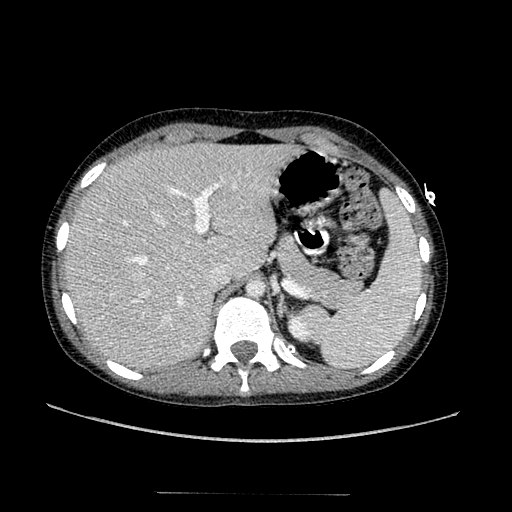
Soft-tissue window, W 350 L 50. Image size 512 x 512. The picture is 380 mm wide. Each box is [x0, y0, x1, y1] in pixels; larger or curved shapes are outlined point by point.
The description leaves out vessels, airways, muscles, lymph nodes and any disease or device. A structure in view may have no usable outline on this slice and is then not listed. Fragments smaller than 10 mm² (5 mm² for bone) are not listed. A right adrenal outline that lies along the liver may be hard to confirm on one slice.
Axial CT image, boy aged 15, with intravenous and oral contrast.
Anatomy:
Spinal canal: [228, 340, 259, 361]
Liver: outline 183,143 296,144 303,147 279,168 269,192 276,233 267,258 258,268 214,294 211,330 203,348 194,356 172,365 150,370 135,369 99,352 78,327 76,310 62,276 68,231 79,196 109,166 131,154
Spleen: outline 382,187 396,196 413,227 421,261 417,305 396,346 367,365 338,369 325,362 299,311 307,304 318,304 332,318 374,280 389,240 388,222 379,196
Stomach: outline 308,149 324,151 339,161 344,172 343,187 335,199 324,207 304,215 289,215 276,202 276,181 285,166
Pancreas: outline 285,231 292,235 299,250 313,265 331,270 346,279 361,280 363,282 361,290 336,309 314,300 313,296 303,286 287,277 280,267 275,244
Small intestine: [295, 212, 337, 256]
Large intestine: outline 345,161 368,170 369,187 382,213 382,222 377,229 358,228 351,231 355,233 366,231 373,237 370,244 375,253 375,263 367,278 346,276 340,270 338,263 337,248 345,242 348,233 342,227 340,220 347,182
Left adrenal gland: [277, 292, 285, 319]
Left kidney: [287, 317, 310, 342]
Skeleton: [57, 222, 68, 249]; outline 65,293 68,295 73,306 74,315 76,318 75,323 69,318 63,308 62,296; outline 103,163 104,166 97,177 89,184 82,187 81,183 84,176 92,168; outline 108,360 122,365 129,370 140,374 141,377 138,379 130,379 117,374 108,366; [204, 349, 209, 355]; outline 240,297 257,302 267,314 269,328 273,334 270,349 278,364 278,367 272,371 269,371 260,361 250,361 257,353 258,348 254,341 248,339 238,340 230,346 230,351 237,361 228,361 218,370 211,366 219,352 214,335 219,311 231,299; [239, 370, 248, 391]; outline 276,338 282,341 284,345 293,353 292,355 304,364 303,367 293,365 285,361 278,354 274,347 274,340; outline 390,351 392,351 394,354 386,364 372,372 363,372 376,360; outline 396,188 402,189 410,195 414,203 414,210 412,212 409,211 403,204 396,191; [415, 293, 426, 319]; [419, 237, 429, 261]
Outer skin contour: outline 178,108 257,112 306,110 349,120 377,137 431,194 447,257 445,299 427,346 396,382 370,395 318,405 203,409 156,403 119,391 95,378 66,354 50,325 42,291 42,248 52,209 72,174 105,138 137,118